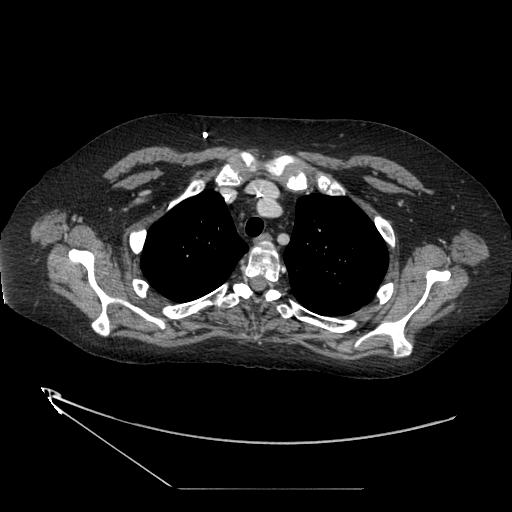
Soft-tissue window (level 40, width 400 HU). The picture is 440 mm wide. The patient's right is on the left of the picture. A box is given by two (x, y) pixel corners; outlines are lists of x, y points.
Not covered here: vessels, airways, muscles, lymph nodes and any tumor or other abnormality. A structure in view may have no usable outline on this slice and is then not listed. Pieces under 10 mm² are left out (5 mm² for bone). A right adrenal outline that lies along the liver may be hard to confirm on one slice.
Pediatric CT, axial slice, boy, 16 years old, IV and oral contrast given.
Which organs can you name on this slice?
Right lung, spinal canal, esophagus and left lung.
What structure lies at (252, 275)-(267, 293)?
Spinal canal.
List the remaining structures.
Right lung: outline (208, 190) (223, 199) (235, 231) (247, 245) (247, 250) (220, 285) (200, 297) (175, 301) (157, 290) (142, 270) (146, 237) (150, 228) (175, 206)
Esophagus: (254, 234)-(269, 241)
Left lung: outline (311, 194) (349, 199) (372, 222) (387, 251) (387, 268) (375, 292) (365, 304) (350, 313) (321, 315) (305, 307) (292, 292) (284, 251) (294, 229) (296, 203)
Bones: outline (72, 249) (87, 250) (94, 255) (95, 280) (97, 285) (106, 295) (125, 301) (139, 308) (150, 316) (160, 319) (165, 326) (161, 328) (157, 324) (148, 321) (143, 316) (120, 302) (110, 302) (106, 306) (106, 315) (110, 326) (109, 332) (106, 335) (103, 335) (96, 331) (92, 327) (92, 323) (100, 315) (102, 310) (102, 303) (98, 295) (89, 284) (87, 277) (88, 274) (85, 266) (81, 263) (72, 264) (69, 261) (68, 252); (129, 230)-(146, 253); (132, 279)-(148, 297); outline (238, 283) (246, 284) (252, 293) (247, 298) (239, 295) (237, 297) (239, 301) (235, 305) (230, 307) (225, 306) (223, 303) (220, 305) (209, 304) (200, 308) (195, 313) (177, 319) (170, 318) (163, 312) (163, 309) (168, 305) (174, 306) (191, 302) (209, 294) (224, 284) (227, 286) (224, 295) (227, 296) (229, 294) (233, 294) (233, 286); outline (194, 180) (203, 180) (203, 186) (200, 191) (182, 199) (168, 208) (169, 204) (180, 197); (216, 164)-(241, 185); (241, 152)-(253, 166); (245, 243)-(284, 282); (265, 289)-(281, 301); outline (284, 155) (291, 157) (293, 161) (288, 163) (279, 175) (273, 174) (268, 170) (267, 166) (275, 159); outline (290, 300) (306, 310) (319, 316) (336, 318) (340, 320) (353, 320) (355, 322) (355, 325) (347, 331) (338, 333) (331, 332) (322, 327) (305, 322) (296, 318) (293, 315) (291, 315) (290, 317) (294, 321) (290, 321) (286, 317) (283, 317) (277, 309) (277, 307) (282, 304) (290, 309) (292, 307); (287, 171)-(307, 190); outline (321, 175) (328, 178) (331, 182) (336, 182) (340, 185) (344, 193) (328, 193) (327, 192) (330, 188) (329, 185) (325, 189) (320, 188) (318, 185) (318, 178); outline (430, 269) (438, 271) (447, 270) (450, 273) (450, 278) (446, 283) (440, 281) (434, 282) (430, 287) (428, 296) (425, 301) (408, 318) (405, 323) (403, 333) (404, 337) (411, 345) (410, 352) (406, 355) (395, 355) (393, 342) (391, 336) (388, 334) (371, 335) (362, 340) (356, 347) (355, 343) (361, 337) (372, 332) (386, 321) (393, 322) (401, 319) (417, 304) (425, 291) (425, 275) (426, 272); outline (376, 217) (380, 217) (390, 225) (393, 231) (394, 245) (391, 245) (378, 230) (374, 222) (374, 219); (377, 283)-(393, 304)
Skin surface: outline (170, 112) (205, 116) (366, 120) (393, 126) (423, 139) (482, 184) (508, 223) (511, 271) (506, 302) (492, 317) (423, 367) (386, 379) (356, 379) (319, 371) (264, 369) (225, 363) (123, 363) (88, 353) (14, 311) (1, 291) (0, 239) (2, 229) (22, 196) (46, 172) (107, 130) (135, 118)